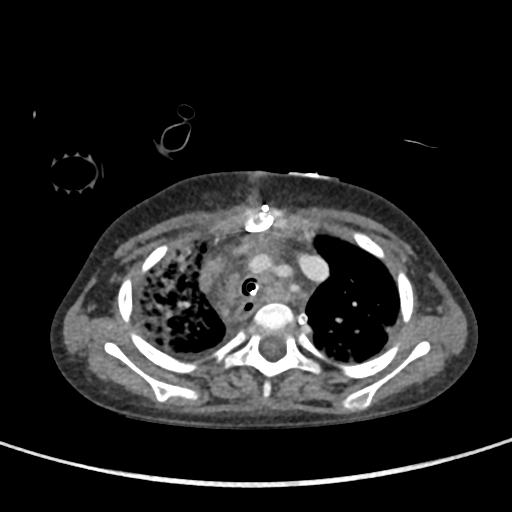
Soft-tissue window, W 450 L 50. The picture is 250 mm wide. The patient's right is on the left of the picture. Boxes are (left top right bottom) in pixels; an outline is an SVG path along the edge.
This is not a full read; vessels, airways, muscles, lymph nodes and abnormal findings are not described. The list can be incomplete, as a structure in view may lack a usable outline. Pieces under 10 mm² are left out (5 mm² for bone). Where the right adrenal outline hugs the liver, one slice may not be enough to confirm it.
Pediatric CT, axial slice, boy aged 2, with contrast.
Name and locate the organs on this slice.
- Right lung: (169 298 225 352)
- Esophagus: (234 298 259 321)
- Thymus: (245 234 279 259)
- Vertebral canal: (261 336 284 359)
- Left lung: outline M320 235L347 242L379 260L397 290V315L394 322L385 328L384 344L376 353L360 361L352 357H336L314 343V331L308 322L306 306L315 290L330 275L328 263L314 244Z
- Bone: outline M108 342L114 344L138 369L146 375L160 382L191 390L196 397L187 398L181 395H170L163 401H160L156 397V394L151 385L141 375L119 358L113 356L105 350L104 346Z; (118 280 131 321); outline M133 334L174 360L183 364L192 365L194 366V368L190 371L178 372L167 369L154 363L138 349L132 339Z; (142 246 166 270); outline M240 332L243 333L244 338L238 344L227 351L220 359H218L216 353Z; outline M255 335L259 336L258 352L267 361L276 362L281 359L287 352L286 341L288 337H291L297 350L312 364H315L318 371L315 372L300 367H290L279 373L268 376L256 367L245 363L240 365L231 364L226 366V359L244 348Z; (255 303 292 329); outline M301 334H303L307 338L321 356L316 355L307 349L300 342L299 337Z; outline M423 341H426L429 344L428 351L423 355L408 362L400 370L380 385L374 392L367 405L361 409H355L352 411L344 408L342 402L346 397L370 386L390 374L409 356L415 347Z; outline M394 347H397V349L392 359L382 369L375 373L364 377H352L346 374L343 367L344 366H353L370 361L381 356Z; (354 234 383 256); (398 273 412 321)
- Body surface (skin): outline M234 170H263L301 179L348 182L378 194L402 210L435 247L473 311L477 342L473 356L459 378L432 401L408 411L351 423L289 429H208L153 423L103 409L77 391L58 368L50 344V331L62 299L98 239L119 216L153 194L193 176Z